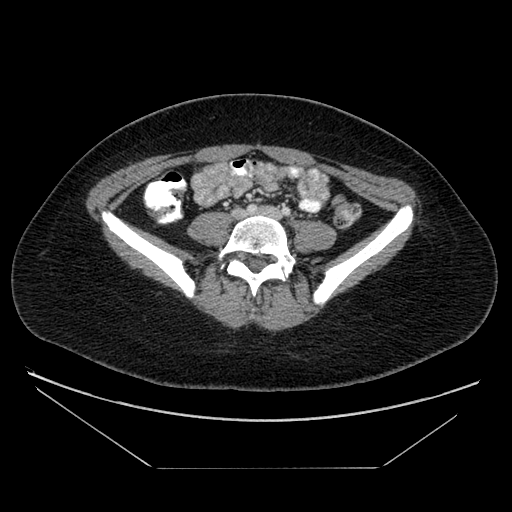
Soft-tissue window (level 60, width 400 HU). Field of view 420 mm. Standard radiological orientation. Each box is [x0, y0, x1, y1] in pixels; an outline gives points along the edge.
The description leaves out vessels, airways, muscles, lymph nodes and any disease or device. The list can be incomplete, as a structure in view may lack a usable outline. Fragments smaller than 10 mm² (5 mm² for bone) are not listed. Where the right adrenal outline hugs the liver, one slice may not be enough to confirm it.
Axial CT, 13 y, female, IV and oral contrast given.
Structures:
Large intestine: [143, 169, 186, 224]; [331, 193, 361, 229]. Small intestine at outline 243,158 265,160 278,166 314,166 328,176 329,198 317,212 302,211 299,208 298,181 294,177 286,176 277,191 267,192 261,185 254,183 251,189 240,197 226,197 206,208 194,202 190,179 195,172 206,164. Bones at outline 104,212 110,213 140,237 179,259 183,270 193,281 193,294 191,296 187,295 157,264 126,243 113,232 102,217; outline 258,215 269,217 282,227 289,254 294,262 284,279 265,279 258,286 254,295 249,283 244,278 228,272 227,267 230,262 238,261 252,273 257,274 266,266 275,264 278,258 273,254 263,253 259,250 257,253 234,250 221,256 220,253 226,246 236,225 246,218; outline 406,206 411,209 412,213 412,218 408,226 377,253 370,256 354,268 326,300 317,303 314,300 314,293 323,282 326,272 364,248 386,227 397,213. The skin surface is at outline 240,93 296,96 333,106 396,136 440,172 485,232 497,266 497,287 491,308 469,338 436,357 377,381 324,391 249,393 231,389 192,391 161,387 83,359 40,339 26,327 12,296 10,275 14,253 27,225 67,171 101,140 142,116 195,98.